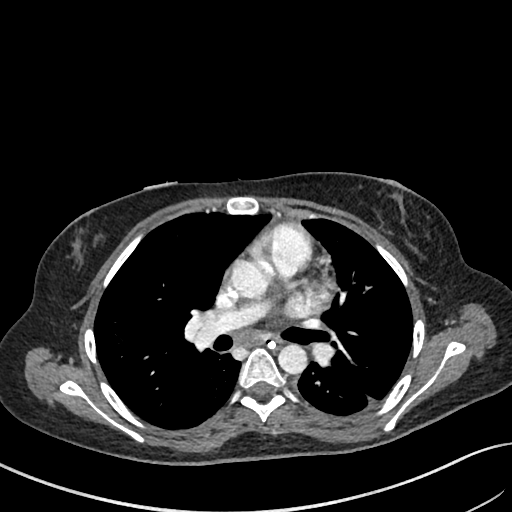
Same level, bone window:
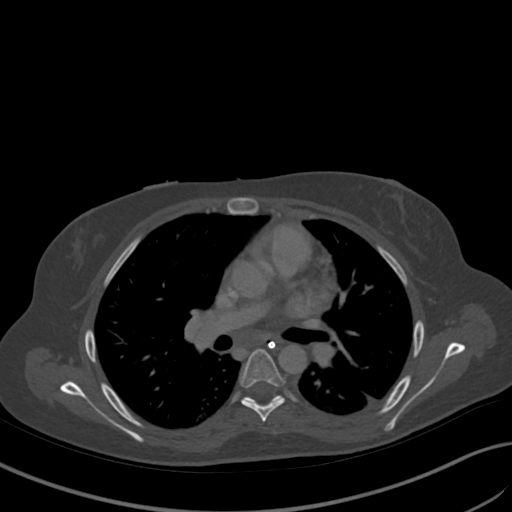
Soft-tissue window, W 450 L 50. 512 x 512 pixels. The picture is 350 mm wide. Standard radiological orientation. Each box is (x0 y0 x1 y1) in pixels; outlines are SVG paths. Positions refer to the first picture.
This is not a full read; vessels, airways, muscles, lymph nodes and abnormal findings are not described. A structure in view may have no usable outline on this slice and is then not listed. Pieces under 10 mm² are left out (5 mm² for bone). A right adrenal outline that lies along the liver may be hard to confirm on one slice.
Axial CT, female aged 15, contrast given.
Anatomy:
The spinal canal is at (250 381 272 399). Right lung: outline M193 212L262 214L265 223L225 270L211 307L203 311L194 310L184 328V337L199 351L210 348L223 334L231 338L229 352L240 363L235 386L225 403L206 420L190 428L170 430L152 425L136 415L109 384L97 358L93 326L104 290L146 234L164 222Z. Left lung at outline M316 218L338 222L368 241L403 284L413 315L411 349L397 381L381 399L345 416L329 414L314 407L303 398L297 386L300 375L310 362L326 366L335 349L328 342L314 341L303 345L282 337V332L293 326L324 329L326 325L321 316L339 289L330 256L303 225L305 220Z. Heart at outline M277 217L301 225L325 250L335 275L336 292L326 309L305 319L277 324L245 321L218 305V290L239 254Z. Esophagus at (263 336 282 355). Right breast: (65 222 110 274). The left breast is at outline M381 179L394 180L402 184L408 190L413 203L417 223L426 247L424 256L411 252L395 232L392 226V210L390 201L386 191L379 182Z. Skeleton at outline M69 380L77 384L87 398L101 412L116 423L135 432L143 440L138 441L128 433L107 420L96 411L83 397L64 393L60 389V386Z; (84 330 95 362); outline M102 383L106 384L115 393L129 413L142 426L136 425L129 421L112 406L102 392Z; outline M138 237L139 240L133 250L119 266L107 284L104 285V280L116 260L131 242Z; (227 197 257 213); (232 392 239 401); outline M258 348L263 349L271 357L278 373L288 387L285 391H281L277 386L268 383L262 379L256 381L248 387H245L240 383L243 367L248 360L250 354Z; outline M276 395H280L284 399V401L269 413L265 421H262L259 415L254 410L245 406L241 402V400L247 396L253 399L258 404L265 405L269 403Z; (287 393 296 401); outline M378 246H380L388 252L400 265L407 279L406 284H404L398 274L380 253L377 247Z; outline M407 375L410 377L409 385L399 401L386 412L379 413L395 386L402 378Z; outline M453 341L463 344L465 346V349L458 354L450 356L444 362L435 379L404 408L397 417L394 426L391 429L386 430V425L401 407L437 372L444 358L446 348Z; (413 320 424 356). The outer skin contour is at outline M306 172H347L393 180L428 200L442 213L466 262L511 289L510 387L399 439L368 449L340 455L299 454L210 465H158L105 455L38 431L1 406V336L28 307L42 256L72 221L93 208L156 184L256 180Z.